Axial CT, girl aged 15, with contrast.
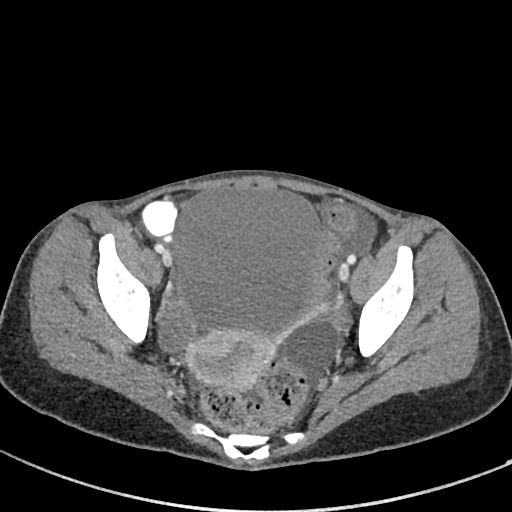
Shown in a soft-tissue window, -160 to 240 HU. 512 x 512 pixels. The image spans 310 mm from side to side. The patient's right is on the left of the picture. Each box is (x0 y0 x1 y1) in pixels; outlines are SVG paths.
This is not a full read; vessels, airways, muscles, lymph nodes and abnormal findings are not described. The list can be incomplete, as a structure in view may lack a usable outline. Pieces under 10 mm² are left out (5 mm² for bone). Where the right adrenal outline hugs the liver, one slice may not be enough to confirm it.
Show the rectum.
Outline M205 386L233 390L243 396L260 401L277 419L279 423L278 430L271 434H265L221 431L217 429L200 407V396Z; about 9.9 cm² on this slice.
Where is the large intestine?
Outline M274 357L281 358L295 370L302 372L306 376L309 385V392L305 403L296 420L289 428L285 427L273 411L255 394L258 381Z; outline M327 200L355 206L358 214V227L353 238L339 252L335 260L332 271L333 287L331 292L319 303L307 307L314 290L322 244V229L318 206Z; about 18.5 cm² on this slice.
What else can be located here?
Small intestine: outline M154 200H172L175 203L177 209V218L173 229V239L170 244L165 243L154 237L146 229L142 221V210L149 202Z; about 4.5 cm² on this slice
Gonads (ovaries): outline M169 312L178 313L183 316L187 321L188 326L189 338L187 345L185 348L175 353L165 352L160 347L158 339L159 321L165 313Z; outline M314 319H323L330 322L339 332V347L335 357L326 368L316 373L305 371L292 365L287 361L283 351L284 339L299 326Z; about 12.6 cm² on this slice
Urinary bladder: outline M212 187L285 190L303 198L315 214L319 249L311 291L298 316L277 335L265 337L228 327L207 326L196 317L184 298L175 257L178 217L192 196Z; about 66.5 cm² on this slice
Uterus and cervix: outline M212 330L244 332L273 346L274 352L271 358L248 389L239 391L228 386L204 383L191 371L186 356L188 345Z; about 14.7 cm² on this slice
Skeleton: outline M109 233L114 237L116 253L120 261L148 292V323L145 336L139 342L132 340L118 327L100 297L97 285L100 259L99 242L103 236Z; outline M197 424H201L207 427L218 437L225 439H227L232 434L266 436L267 439L263 443L253 445L237 444L234 447L244 456H247L261 447L267 446L268 455L261 459H257L254 457L245 458L241 456L232 458L225 452L223 444L217 438L203 433L195 432V426Z; (285 433 302 443); outline M402 245L407 246L412 253V300L404 318L390 336L373 353L365 356L360 351L358 342L360 316L368 300L392 274L397 260L398 248Z
Outer skin contour: outline M228 170H272L298 174L394 208L428 216L443 225L477 261L510 324V395L480 419L420 443L348 459L244 472L91 435L32 409L1 387V300L20 257L39 231L62 213L85 202L124 198L171 182Z